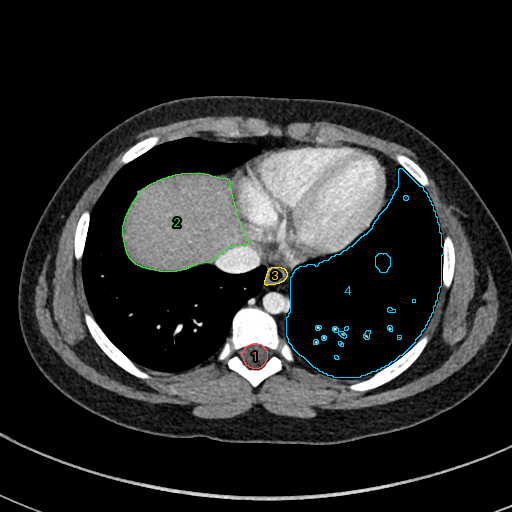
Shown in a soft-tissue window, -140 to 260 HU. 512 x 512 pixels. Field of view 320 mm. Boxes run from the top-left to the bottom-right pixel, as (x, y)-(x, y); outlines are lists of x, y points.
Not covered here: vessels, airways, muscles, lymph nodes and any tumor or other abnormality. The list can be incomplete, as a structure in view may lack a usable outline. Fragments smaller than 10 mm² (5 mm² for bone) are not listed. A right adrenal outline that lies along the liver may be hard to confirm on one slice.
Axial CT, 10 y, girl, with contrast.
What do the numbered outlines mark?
1: vertebral canal
2: liver
3: esophagus
4: left lung
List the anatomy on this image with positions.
[{"structure": "vertebral canal", "location": ["outline (255, 343) (261, 344) (267, 351) (267, 359) (265, 363) (259, 368) (252, 368) (246, 365) (242, 356) (244, 348) (250, 344)"]},
{"structure": "right lung", "location": ["outline (183, 138) (220, 144) (250, 144) (257, 147) (258, 152) (218, 173) (201, 169) (176, 171) (139, 187) (127, 204) (119, 226) (123, 255) (132, 266) (156, 274) (177, 274) (201, 266) (214, 266) (226, 274) (245, 274) (264, 267) (265, 274) (259, 290) (233, 314) (225, 338) (208, 357) (185, 369) (162, 371) (130, 358) (104, 332) (86, 296) (82, 261) (92, 211) (112, 179) (127, 164) (149, 150) with a hole (191, 317) (204, 321) (195, 333) (192, 330) (196, 326) with a hole (181, 321) (184, 327) (176, 336) (174, 347) (171, 333) (175, 324)"]},
{"structure": "left lung", "location": ["outline (399, 168) (423, 187) (437, 217) (443, 247) (437, 300) (421, 334) (394, 361) (360, 377) (333, 377) (313, 367) (288, 342) (286, 317) (290, 311) (290, 277) (299, 266) (316, 266) (339, 254) (365, 234) (397, 188) with a hole (379, 253) (390, 258) (385, 272) (375, 265) (375, 257)"]},
{"structure": "heart", "location": ["outline (309, 145) (355, 147) (375, 156) (387, 175) (385, 199) (369, 225) (342, 248) (293, 265) (282, 265) (270, 261) (245, 230) (234, 195) (233, 178) (245, 162) (256, 156) (280, 148)"]},
{"structure": "esophagus", "location": ["outline (271, 267) (284, 268) (287, 272) (287, 276) (283, 281) (279, 283) (266, 285) (264, 284) (264, 280) (268, 269)"]},
{"structure": "liver", "location": ["outline (181, 173) (204, 173) (229, 179) (237, 216) (248, 243) (228, 247) (211, 262) (176, 271) (159, 271) (137, 265) (128, 257) (124, 246) (122, 225) (126, 213) (147, 185)"]},
{"structure": "bone", "location": ["outline (85, 213) (88, 215) (87, 231) (85, 235) (83, 250) (81, 254) (77, 257) (74, 250) (75, 232) (80, 218)", "outline (87, 316) (93, 320) (109, 341) (140, 372) (145, 374) (147, 377) (140, 377) (124, 369) (116, 363) (99, 346) (90, 332) (86, 321)", "outline (149, 138) (157, 139) (151, 147) (129, 161) (125, 162) (122, 160) (124, 155) (131, 148)", "(220, 344)-(229, 358)", "outline (234, 357) (238, 358) (248, 370) (262, 369) (273, 357) (277, 358) (280, 361) (281, 367) (279, 370) (264, 378) (257, 385) (254, 386) (246, 378) (230, 368) (228, 362)", "outline (247, 308) (260, 310) (272, 318) (275, 324) (278, 340) (275, 348) (271, 348) (256, 342) (238, 348) (234, 347) (234, 318) (241, 310)", "(282, 345)-(291, 359)", "outline (424, 338) (426, 342) (418, 356) (395, 377) (369, 389) (356, 390) (352, 388) (352, 386) (356, 384) (371, 379) (376, 374) (396, 362)", "outline (399, 156) (403, 156) (412, 161) (424, 173) (427, 182) (425, 184) (421, 183) (399, 161)", "outline (447, 239) (450, 240) (454, 250) (453, 275) (448, 285) (444, 282) (443, 277) (444, 245)"]},
{"structure": "body surface (skin)", "location": ["outline (196, 96) (309, 98) (360, 104) (403, 120) (437, 146) (467, 178) (510, 241) (511, 346) (510, 352) (489, 377) (455, 406) (414, 427) (335, 445) (235, 443) (161, 437) (108, 421) (80, 406) (56, 387) (32, 358) (22, 335) (18, 314) (20, 273) (34, 229) (70, 170) (105, 134) (152, 106)"]}]